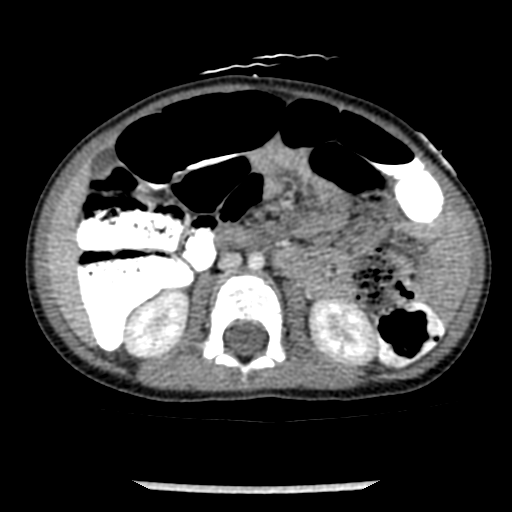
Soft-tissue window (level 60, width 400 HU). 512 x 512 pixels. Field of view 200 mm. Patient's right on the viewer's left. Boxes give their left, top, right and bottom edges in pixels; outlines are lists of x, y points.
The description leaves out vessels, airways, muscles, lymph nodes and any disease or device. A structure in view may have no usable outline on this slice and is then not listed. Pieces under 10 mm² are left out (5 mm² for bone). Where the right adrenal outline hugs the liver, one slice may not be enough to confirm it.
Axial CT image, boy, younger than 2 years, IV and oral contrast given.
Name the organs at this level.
Liver, large intestine, gallbladder, right kidney, small intestine and left kidney.
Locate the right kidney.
Outline (168, 291) (181, 292) (188, 300) (187, 318) (180, 338) (171, 349) (155, 357) (144, 358) (130, 353) (124, 346) (124, 332) (130, 317) (142, 304) (154, 296).
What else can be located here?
- Liver: outline (83, 165) (86, 166) (89, 179) (73, 228) (77, 247) (74, 265) (81, 302) (95, 340) (94, 346) (86, 344) (78, 337) (62, 313) (52, 289) (47, 263) (47, 240) (52, 217) (65, 190)
- Large intestine: outline (232, 89) (266, 90) (284, 98) (286, 106) (279, 129) (261, 147) (186, 169) (153, 192) (157, 201) (178, 204) (190, 216) (209, 214) (218, 219) (215, 261) (198, 272) (189, 284) (164, 288) (133, 307) (124, 322) (119, 345) (113, 350) (106, 350) (96, 339) (78, 280) (76, 227) (86, 190) (91, 182) (105, 176) (117, 164) (116, 140) (135, 119) (180, 98); outline (362, 243) (380, 246) (396, 258) (418, 296) (434, 312) (443, 328) (441, 339) (431, 350) (401, 368) (388, 367) (380, 362) (380, 343) (372, 317) (350, 294) (348, 251) (353, 245)
- Gallbladder: left=88, top=146, right=116, bottom=176
- Small intestine: outline (297, 96) (315, 98) (350, 110) (394, 134) (418, 156) (455, 206) (467, 234) (470, 269) (462, 301) (447, 327) (419, 293) (411, 274) (393, 252) (397, 244) (389, 236) (379, 241) (357, 241) (347, 248) (345, 281) (348, 299) (333, 296) (314, 298) (302, 286) (274, 270) (271, 254) (265, 247) (254, 244) (221, 251) (218, 246) (220, 217) (206, 211) (193, 214) (167, 195) (168, 186) (185, 172) (251, 154) (272, 142) (282, 129) (288, 102)
- Left kidney: outline (322, 299) (337, 299) (347, 302) (357, 307) (366, 316) (376, 338) (376, 353) (370, 361) (360, 365) (341, 363) (323, 354) (315, 346) (309, 329) (309, 314) (312, 304)
- Bones: outline (244, 275) (260, 278) (274, 292) (280, 309) (279, 342) (284, 355) (280, 362) (274, 360) (274, 365) (271, 367) (250, 368) (245, 373) (238, 365) (218, 364) (214, 357) (208, 359) (203, 354) (204, 345) (211, 332) (211, 314) (220, 288) (231, 277) with a hole (238, 317) (260, 321) (270, 337) (266, 354) (244, 367) (223, 353) (221, 338) (225, 327)
- Skin surface: outline (233, 76) (266, 76) (303, 82) (383, 110) (429, 141) (464, 184) (479, 210) (489, 241) (489, 289) (480, 320) (468, 344) (450, 367) (430, 383) (406, 393) (358, 401) (256, 399) (165, 403) (132, 396) (90, 379) (64, 360) (45, 337) (28, 295) (25, 253) (34, 209) (58, 164) (91, 131) (143, 102) (197, 82)